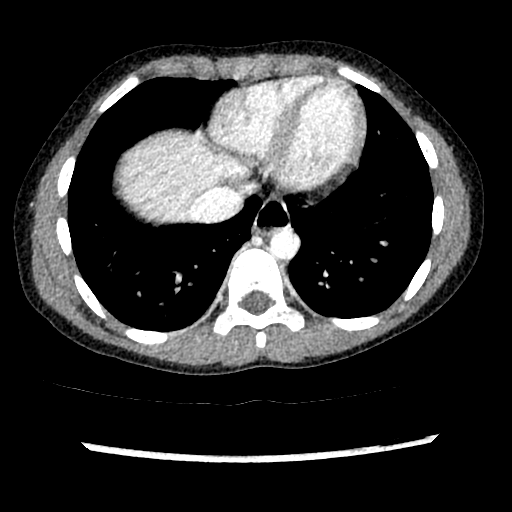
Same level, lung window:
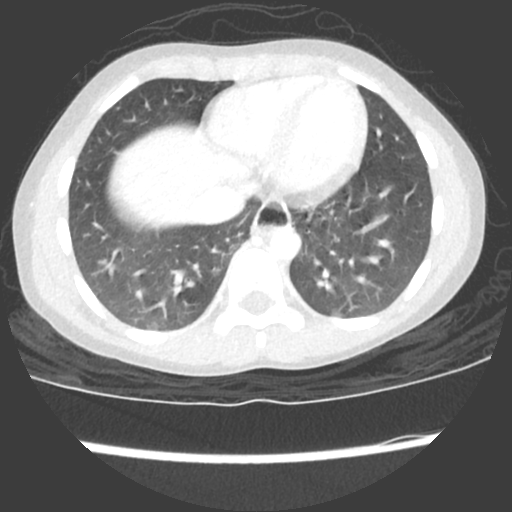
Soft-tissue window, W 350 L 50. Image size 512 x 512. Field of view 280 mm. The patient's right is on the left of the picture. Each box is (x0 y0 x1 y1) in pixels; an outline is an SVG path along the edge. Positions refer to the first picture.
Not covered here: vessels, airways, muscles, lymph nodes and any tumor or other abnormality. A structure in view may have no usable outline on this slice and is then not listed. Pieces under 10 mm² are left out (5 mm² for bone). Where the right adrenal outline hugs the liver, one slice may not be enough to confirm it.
Pediatric CT, axial slice, male aged 9, contrast-enhanced.
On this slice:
- Spinal canal: outline M253 290H262L269 297V306L262 313H251L247 311L244 307V296L249 291Z
- Right lung: outline M155 78H192L208 82L230 80L232 84L207 104L197 125L183 123L156 128L115 153L107 191L118 216L139 229L221 224L237 216L252 197L260 201L249 226V236L232 253L213 298L195 320L177 329H143L120 320L110 311L86 282L78 266L68 224L70 183L78 156L92 129L121 98Z with a hole M103 259L114 265L111 274L100 262Z with a hole M172 269H181L184 278L194 284L189 287L184 282L182 289L174 295L171 289Z with a hole M163 299L166 301L165 317L160 306L153 307Z; 67.5 cm²
- Left lung: outline M358 86L379 95L415 138L427 165L431 185V230L423 259L395 299L380 311L341 317L324 315L313 309L290 279V263L300 251L302 238L293 225L289 209L313 210L360 167L368 134V114Z with a hole M384 215L387 217L381 223L361 232L365 225Z with a hole M379 239H386L390 246H379Z with a hole M324 268L330 273V290L317 284Z; 57.4 cm²
- Heart: outline M289 73L327 74L344 79L359 95L366 118L365 140L355 168L329 193L305 203L244 182L209 152L201 132L205 116L224 92L251 80Z; 48.9 cm²
- Esophagus: outline M271 196L277 197L285 205L289 215L290 225L286 230L280 233L268 237H262L253 233L251 227L258 210L263 203Z; 3.5 cm²
- Liver: outline M170 130L192 134L220 165L251 190L235 214L207 223L158 222L141 217L121 200L116 190L120 158L144 140Z; 27.0 cm²
- Bones: outline M60 218H63L65 220L69 232L70 250L67 254L62 249L57 238L56 224Z; outline M69 158H73L74 160L73 170L71 173L67 190L61 196L58 193L57 180L62 166Z; outline M75 276L80 277L94 295L105 316L104 317L98 315L83 299L75 285Z; outline M131 77L136 78L137 83L110 106L101 111L99 109L103 102L125 81Z; outline M131 329L159 332L165 334L167 337L164 341L157 344H144L132 339L127 335L126 332Z; outline M243 248L247 250L257 248L274 257L280 271L285 304L303 319V326L298 330L293 331L285 324L276 322L262 328L236 324L224 335L214 331L217 319L229 305L230 273L233 262L244 250Z with a hole M252 289H260L268 293L276 303L259 315L239 308L236 303Z; (256 332 265 347); outline M365 317H374L377 318L378 321L369 328L360 330H346L336 325L333 321L334 319H350Z; outline M341 68H347L367 78L379 88V91L370 89L344 76L339 71Z; outline M426 260H429L430 268L425 279L418 290L409 299H405L406 292L414 275Z; outline M418 132H421L425 135L433 146L437 157V165L435 167H431L424 156L416 136Z; outline M438 196L441 198L443 203L444 218L441 229L439 232L435 233L432 226V211L434 206V200Z
- Skin surface: outline M283 40L334 42L372 56L412 86L462 139L477 165L483 189L481 244L473 267L462 284L434 313L406 331L350 357L310 367H258L215 375L175 373L97 353L59 332L33 307L24 293L14 243V210L28 169L72 102L106 67L144 48L165 44L245 46Z